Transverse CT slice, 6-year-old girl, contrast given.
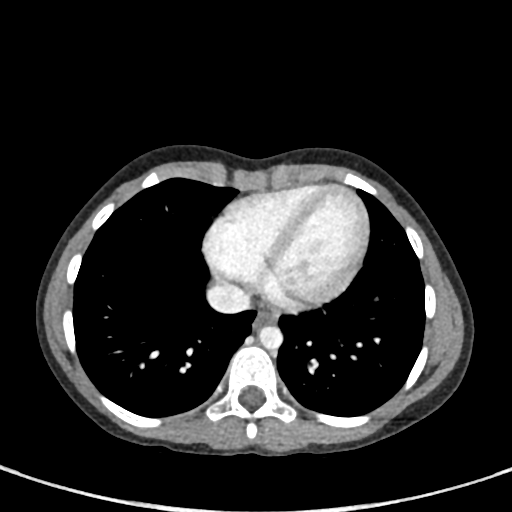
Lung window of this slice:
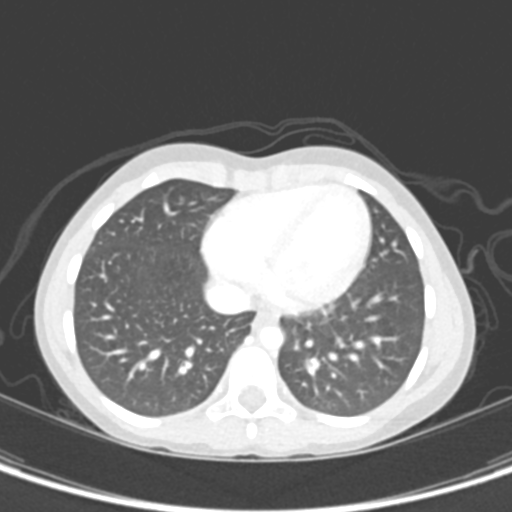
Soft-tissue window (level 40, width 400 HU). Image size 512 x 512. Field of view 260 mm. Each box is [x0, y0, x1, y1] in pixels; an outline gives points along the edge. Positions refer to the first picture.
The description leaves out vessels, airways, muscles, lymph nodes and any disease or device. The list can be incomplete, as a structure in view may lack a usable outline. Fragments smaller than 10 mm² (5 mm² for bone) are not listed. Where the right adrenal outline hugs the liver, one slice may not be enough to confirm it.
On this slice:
The spinal canal is at outline 250,386 257,387 262,391 265,396 264,403 258,409 251,412 244,408 238,400 241,392. The right lung is at outline 172,178 235,191 234,196 211,216 201,238 199,252 207,276 204,297 208,305 220,314 249,310 255,314 249,333 231,355 219,381 205,400 185,411 151,417 116,403 102,393 88,376 76,348 74,285 84,255 98,229 135,195 with a hole 154,349 158,349 160,354 150,360 148,355 with a hole 185,361 192,365 181,374 178,370. Left lung: outline 362,192 372,196 391,215 404,232 417,259 423,282 423,330 417,356 404,381 390,397 364,413 334,415 301,403 282,378 278,354 286,333 280,320 316,312 326,316 365,266 372,239 372,223 with a hole 373,335 395,339 382,340 377,346 370,339 with a hole 314,356 320,361 320,367 311,376 305,369 305,360. Heart: outline 321,184 338,184 351,189 367,214 368,238 363,258 353,278 337,295 313,307 288,309 254,295 210,270 203,252 203,239 229,203 253,194. The esophagus is at [253, 310, 274, 330]. Bones: [63, 312, 74, 351]; [67, 255, 80, 283]; [92, 204, 113, 229]; outline 102,398 105,398 121,408 138,416 159,420 159,423 156,426 152,427 140,427 128,423 108,409 103,403; [142, 173, 158, 187]; outline 250,347 259,348 268,356 275,374 275,393 281,402 295,412 291,421 285,422 274,415 254,416 254,413 266,402 264,391 254,384 248,384 241,388 237,396 238,403 248,412 249,417 228,414 212,420 208,416 207,411 210,406 222,400 228,393 230,370 234,358 239,351; [246, 423, 256, 438]; outline 319,415 327,415 342,418 366,417 367,420 357,426 338,427 332,426 321,421 318,417; [344, 174, 375, 193]; [406, 348, 427, 388]; [407, 228, 423, 257]; [425, 286, 435, 317]. Skin surface: outline 172,145 209,146 256,158 302,148 335,148 358,154 392,176 431,222 457,269 470,303 473,317 471,355 465,373 450,397 433,412 394,435 335,455 193,457 157,447 130,445 95,423 60,385 42,352 36,329 40,281 62,234 94,193 133,159.